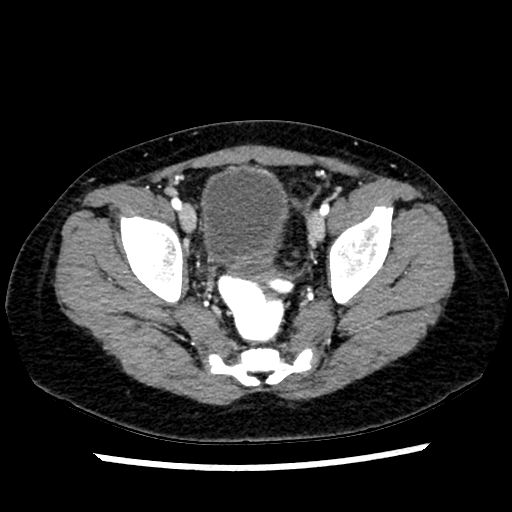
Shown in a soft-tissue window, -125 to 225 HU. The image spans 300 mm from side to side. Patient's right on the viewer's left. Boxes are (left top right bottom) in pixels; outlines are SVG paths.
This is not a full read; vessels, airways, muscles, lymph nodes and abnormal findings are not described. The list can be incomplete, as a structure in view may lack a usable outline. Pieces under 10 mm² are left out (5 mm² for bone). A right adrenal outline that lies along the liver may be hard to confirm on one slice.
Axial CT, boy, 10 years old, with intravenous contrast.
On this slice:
| Organ or tissue | Where |
|---|---|
| Urinary bladder | outline M240 165L260 168L280 180L287 196L286 220L269 252L249 258L209 259L201 213L202 188L214 173Z; 24.0 cm² |
| Rectum | outline M275 273L289 278L295 284L284 302L282 325L270 341L247 342L238 334L232 315L218 293L217 280L223 274L263 279Z; 13.2 cm² |
| Bones | outline M135 216L166 225L179 242L182 253V281L180 295L173 302L161 298L142 283L130 266L121 239V219Z; outline M306 349L310 350L312 354L309 361L310 367L303 371L292 372L275 384L266 382L268 377L275 371L273 369L247 370L246 374L254 377L259 383L257 385H246L231 374L213 373L209 361V357L215 354L221 358L226 366L232 367L241 363V356L245 352L252 350H274L278 353L279 360L282 363L292 366L297 357Z; outline M376 206L392 209L387 253L380 268L370 279L348 300L340 303L332 293L330 250L347 229L368 218Z |
| Skin surface | outline M235 120L303 122L383 146L418 165L456 203L491 249L510 289L489 358L472 384L420 415L348 437L294 443L197 445L148 437L111 425L52 397L34 381L14 338L5 295L16 257L36 224L86 170L102 159L172 132Z |